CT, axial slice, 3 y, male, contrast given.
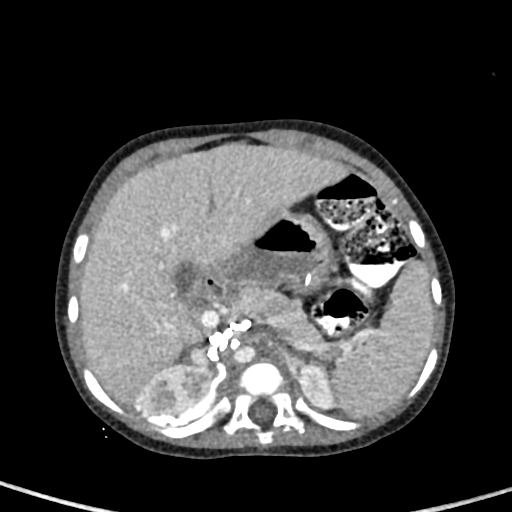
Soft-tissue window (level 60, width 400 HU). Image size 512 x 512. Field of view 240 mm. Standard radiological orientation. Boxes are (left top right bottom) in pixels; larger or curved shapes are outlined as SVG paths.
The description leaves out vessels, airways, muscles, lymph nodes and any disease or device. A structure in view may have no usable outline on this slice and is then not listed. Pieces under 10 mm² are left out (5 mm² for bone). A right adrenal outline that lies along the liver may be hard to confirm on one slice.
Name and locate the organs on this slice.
The liver is at outline M229 145L294 150L338 162L349 170L275 212L245 243L209 269H198L189 259L177 263L173 268L175 293L191 312L202 340L183 348L174 361L152 375L131 402L118 401L90 368L83 345L82 282L100 220L115 192L138 172L168 160Z; about 70.0 cm² on this slice. Right kidney at outline M177 364L201 366L210 370L212 374L211 384L204 399L195 407L177 414L153 415L141 410L136 405V398L141 390L159 372Z; about 6.4 cm² on this slice. The gallbladder is at outline M184 262H191L193 264L196 270V275L189 290L185 294L180 295L176 288L175 269L178 265Z; about 1.2 cm² on this slice. The duodenum is at outline M207 272L214 273L226 288V296L224 298L214 299L208 296L205 292L202 284V279Z; about 1.1 cm² on this slice. Right adrenal gland: (210 363 225 393). The stomach is at outline M283 210L310 214L325 230L333 251V267L326 282L308 294L296 293L283 284L225 283L218 268L270 218Z; about 14.3 cm² on this slice. Pancreas: outline M250 287L273 289L290 299H299L305 318L317 329L323 339L338 344L340 353L326 362L302 350H296L261 315L254 311L243 313L239 307L238 294L242 289Z; about 7.3 cm² on this slice. The spinal canal is at outline M258 400H266L275 407V415L268 423H256L249 415L250 407L254 402Z. Left adrenal gland: (283 352 303 375). Left kidney at outline M308 364L317 366L325 372L329 380L336 403L335 406L331 409L327 410L315 405L308 399L302 390L299 380L300 371L305 365Z; about 2.6 cm² on this slice. Large intestine: outline M340 286L351 288L359 293L369 306V315L350 334L337 338L329 337L315 325L310 317V309L319 294L328 289Z; outline M354 171L377 187L402 220L418 250L415 258L379 288L363 283L351 273L339 244V238L345 231L329 227L313 205L315 192Z; about 20.7 cm² on this slice. Small intestine: outline M334 276H347L356 279L367 288L373 291L377 301L376 304L372 306L367 298L361 292L350 285L338 284L327 286V283Z; about 1.1 cm² on this slice. Spleen: outline M418 260L424 264L429 277L432 311L431 340L421 369L405 394L390 406L369 415L348 413L338 404L332 376L336 368L376 329L391 305L392 291L399 276L411 262Z; about 18.9 cm² on this slice. Skeleton at (68 297 78 321); (74 235 88 262); outline M86 370L92 374L105 394L121 410V412L112 409L100 401L92 393L84 377V373Z; outline M211 415H213V421L209 426L201 431L187 436L176 438L170 437L162 432L163 430L173 426H178L187 422L199 420Z; (220 401 230 411); outline M240 395H248L251 397L252 400L247 407V416L251 422L258 427V429L253 427H239L233 433L229 434L224 429V427L228 425L231 421L235 410L236 399Z; outline M258 363L271 364L275 367L281 377V382L276 389L270 394L259 393L253 395L240 384L244 372L249 367Z; (258 432 272 443); outline M278 393H286L289 396L293 415L303 425L302 427L304 430L302 433H300L292 425H290L289 429L287 430H284L286 427L285 424L279 426L274 425V420L278 413V408L272 396Z; outline M299 398H301L311 410L319 414L341 421L350 422L356 425L354 428L348 430H338L325 426L315 420L308 413L296 407V402Z; (410 221 424 246); outline M432 350H435L436 353V360L434 366L422 385L412 395H410V393L420 378L427 359Z; (431 279 441 303). Outer skin contour at outline M272 119L321 122L357 136L392 165L419 200L441 240L454 285L453 326L443 371L426 404L407 424L369 445L344 453L322 457L254 456L211 460L171 457L149 451L116 432L89 408L64 363L56 333L54 302L58 263L67 230L96 172L129 141L155 130L176 126Z.